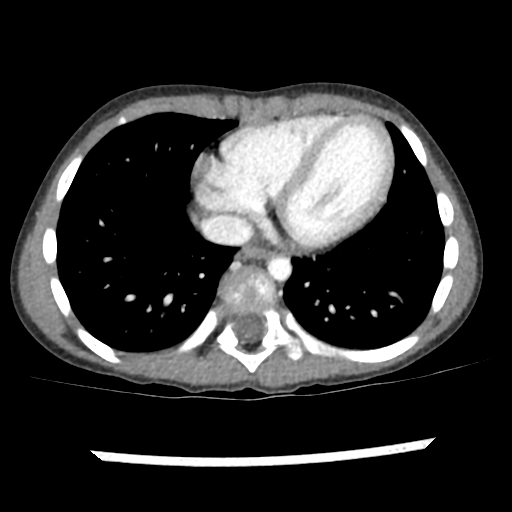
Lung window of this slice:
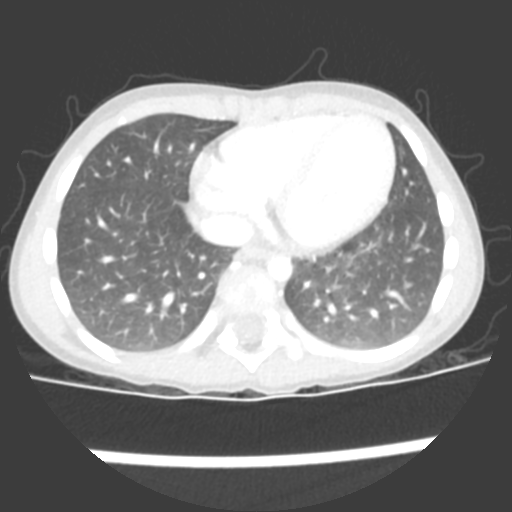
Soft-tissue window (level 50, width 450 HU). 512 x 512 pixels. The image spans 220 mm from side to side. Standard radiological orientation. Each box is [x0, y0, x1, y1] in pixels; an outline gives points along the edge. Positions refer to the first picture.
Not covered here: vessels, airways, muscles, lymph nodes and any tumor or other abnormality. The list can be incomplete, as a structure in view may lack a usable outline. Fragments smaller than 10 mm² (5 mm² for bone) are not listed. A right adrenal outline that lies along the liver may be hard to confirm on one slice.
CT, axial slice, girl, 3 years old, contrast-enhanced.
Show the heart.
Outline 328,112 370,116 385,128 391,140 393,165 389,186 380,206 364,223 334,243 308,251 289,251 235,241 217,234 204,223 194,205 192,174 198,158 207,147 240,128.
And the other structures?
Right lung: outline 154,114 184,114 234,122 231,128 212,139 195,156 189,172 188,198 181,204 195,233 210,244 234,251 231,260 217,276 215,293 205,314 182,339 157,348 138,343 122,349 99,339 73,309 58,270 58,221 64,199 90,151 113,130 with a hole 169,291 174,293 174,300 168,314 161,320 161,299 with a hole 130,292 137,293 138,298 124,304 121,299
Spinal canal: [235, 313, 265, 342]
Esophagus: [244, 247, 274, 258]
Left lung: outline 390,125 409,145 435,197 443,230 439,280 426,313 408,333 384,344 364,341 356,335 333,342 327,335 313,333 298,320 284,298 284,289 294,273 295,261 315,262 318,257 333,252 361,232 387,204 396,169 with a hole 388,288 396,290 409,308 387,296 385,291 with a hole 328,301 335,305 338,313 330,317 332,322 325,324 323,317 328,314 325,306
Bones: [42, 229, 56, 263]; [50, 278, 69, 315]; [56, 157, 80, 200]; [78, 329, 118, 362]; [180, 311, 216, 351]; outline 270,309 278,314 279,323 282,328 292,339 297,341 295,344 299,346 301,355 297,359 293,359 289,355 290,348 286,344 277,344 270,354 265,357 251,372 237,358 225,352 220,347 217,339 225,328 230,325 237,339 237,343 234,347 238,351 249,355 254,355 263,351 265,348 262,341 267,333 267,318 264,312; [253, 276, 273, 298]; outline 289,313 294,322 308,336 327,347 340,351 375,350 389,346 412,336 416,336 417,340 411,347 402,353 380,362 355,361 340,355 337,352 331,355 312,353 306,348 300,336 293,329 288,327 286,323 286,316; [401, 126, 426, 165]; [433, 275, 452, 311]; [437, 193, 453, 225]; [444, 237, 458, 268]
Skin surface: outline 314,82 362,86 395,100 426,130 455,173 479,233 482,275 471,310 446,340 413,363 380,377 313,387 286,395 266,395 252,392 191,393 132,383 76,367 54,355 34,338 20,319 12,298 11,264 16,241 48,170 70,138 95,112 123,94 151,86 206,85 262,90